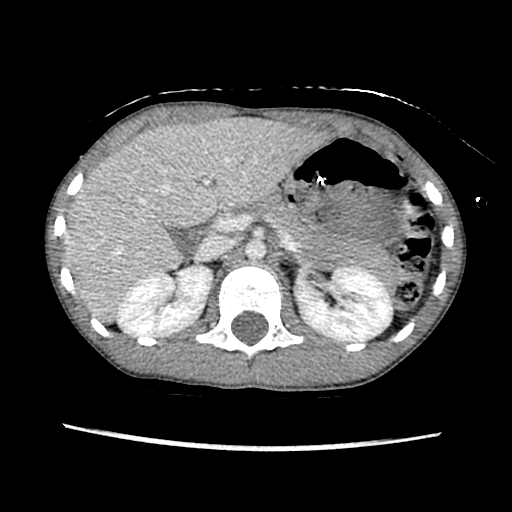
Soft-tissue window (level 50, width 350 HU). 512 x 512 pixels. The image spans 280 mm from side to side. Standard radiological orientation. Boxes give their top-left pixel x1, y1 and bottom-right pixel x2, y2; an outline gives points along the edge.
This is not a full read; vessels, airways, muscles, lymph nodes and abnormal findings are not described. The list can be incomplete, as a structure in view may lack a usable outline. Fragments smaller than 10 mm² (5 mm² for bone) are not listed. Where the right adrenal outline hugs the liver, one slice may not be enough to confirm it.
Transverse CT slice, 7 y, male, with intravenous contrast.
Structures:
| Structure | Location |
|---|---|
| Spinal canal | x1=233 y1=312 x2=266 y2=342 |
| Liver | outline [236, 117, 272, 120, 326, 130, 330, 134, 299, 155, 256, 199, 224, 208, 197, 224, 167, 227, 180, 262, 172, 267, 154, 267, 137, 276, 121, 293, 113, 323, 103, 322, 83, 300, 66, 250, 67, 217, 82, 184, 106, 157, 140, 134, 181, 122]; about 76.4 cm² on this slice |
| Stomach | outline [342, 135, 373, 146, 399, 171, 406, 191, 406, 207, 403, 223, 394, 237, 376, 243, 343, 239, 311, 224, 287, 204, 283, 189, 292, 169, 312, 150]; about 29.5 cm² on this slice |
| Pancreas | outline [277, 191, 285, 206, 299, 220, 315, 230, 359, 246, 382, 245, 389, 248, 392, 255, 390, 289, 375, 273, 356, 264, 344, 263, 327, 271, 315, 268, 291, 233, 271, 213, 265, 212, 253, 216, 248, 213, 246, 209, 248, 206]; about 11.6 cm² on this slice |
| Large intestine | outline [414, 183, 420, 185, 432, 206, 437, 235, 434, 262, 425, 291, 416, 306, 403, 315, 397, 309, 393, 299, 396, 246, 408, 218]; about 11.4 cm² on this slice |
| Right kidney | outline [191, 265, 206, 266, 212, 275, 205, 304, 191, 325, 172, 334, 149, 337, 129, 335, 120, 328, 117, 322, 118, 306, 134, 282, 150, 272, 162, 271, 172, 275]; about 15.4 cm² on this slice |
| Left kidney | outline [342, 266, 352, 266, 370, 273, 389, 295, 393, 315, 386, 329, 375, 337, 362, 341, 332, 339, 312, 328, 298, 310, 294, 296, 296, 281, 306, 278, 321, 284]; about 16.8 cm² on this slice |
| Skeleton | x1=54 y1=216 x2=65 y2=235; x1=60 y1=268 x2=74 y2=292; x1=67 y1=174 x2=82 y2=194; x1=91 y1=318 x2=108 y2=336; x1=138 y1=337 x2=155 y2=345; outline [244, 266, 264, 269, 274, 277, 280, 293, 281, 324, 292, 335, 302, 336, 301, 342, 286, 346, 277, 345, 272, 349, 262, 348, 249, 354, 241, 349, 228, 350, 196, 339, 198, 335, 209, 332, 218, 324, 222, 283, 232, 271] with a hole [245, 309, 262, 313, 269, 325, 266, 335, 253, 346, 247, 346, 238, 340, 230, 329, 232, 319]; x1=347 y1=343 x2=364 y2=351; x1=394 y1=323 x2=413 y2=341; x1=424 y1=182 x2=441 y2=204; x1=434 y1=272 x2=445 y2=294; x1=442 y1=226 x2=453 y2=246 |
| Outer skin contour | outline [170, 99, 207, 99, 251, 107, 341, 108, 386, 124, 411, 144, 448, 187, 459, 210, 466, 240, 465, 266, 455, 297, 425, 340, 377, 379, 359, 387, 322, 392, 214, 389, 138, 379, 126, 375, 105, 360, 71, 323, 54, 291, 44, 251, 46, 215, 62, 178, 110, 125, 136, 108] |